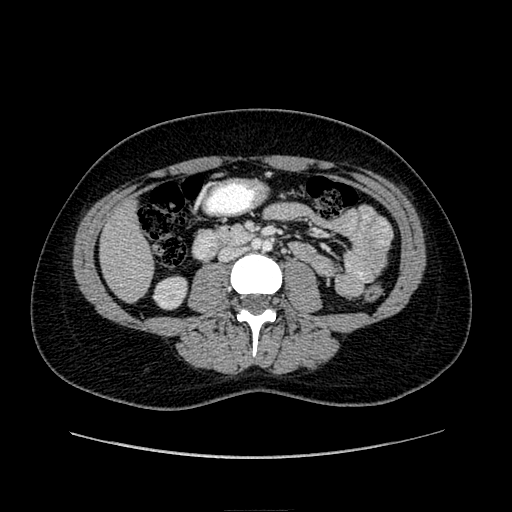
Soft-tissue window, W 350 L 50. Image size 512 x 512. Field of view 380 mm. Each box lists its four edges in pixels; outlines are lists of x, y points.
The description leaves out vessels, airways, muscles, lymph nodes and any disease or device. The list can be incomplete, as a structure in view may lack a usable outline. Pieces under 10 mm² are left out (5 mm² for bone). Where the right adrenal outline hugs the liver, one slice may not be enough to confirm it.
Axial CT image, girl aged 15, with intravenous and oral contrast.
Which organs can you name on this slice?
Liver, stomach, duodenum, small intestine, large intestine and right kidney.
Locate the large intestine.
Outline (195, 173) (203, 175) (204, 183) (185, 219) (183, 235) (188, 248) (187, 259) (178, 267) (167, 267) (156, 258) (153, 244) (140, 223) (138, 206) (153, 186) (166, 180); left=305, top=175, right=359, bottom=219; left=365, top=284, right=384, bottom=303; 32.2 cm².
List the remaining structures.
Liver: outline (128, 200) (137, 201) (137, 222) (154, 263) (153, 275) (147, 291) (134, 302) (122, 300) (109, 287) (102, 272) (99, 255) (100, 237) (106, 222) (119, 206); 22.0 cm²
Stomach: left=200, top=178, right=270, bottom=217; 11.6 cm²
Duodenum: left=192, top=224, right=251, bottom=261; 7.9 cm²
Small intestine: outline (279, 202) (302, 204) (324, 221) (333, 221) (352, 208) (366, 204) (385, 218) (393, 229) (386, 268) (364, 286) (359, 297) (347, 299) (340, 296) (332, 278) (299, 260) (287, 245) (290, 241) (304, 242) (342, 265) (344, 254) (352, 248) (350, 240) (340, 233) (306, 221) (263, 219) (265, 206); 32.7 cm²
Right kidney: left=154, top=276, right=187, bottom=309; 4.9 cm²
Bones: left=230, top=254, right=281, bottom=294; outline (267, 309) (269, 309) (275, 314) (275, 319) (273, 321) (266, 320) (260, 326) (258, 332) (256, 352) (255, 355) (253, 355) (252, 329) (247, 321) (240, 321) (238, 320) (237, 316) (242, 310) (246, 310) (252, 315) (259, 315)
Skin surface: outline (241, 108) (295, 110) (355, 126) (392, 148) (429, 188) (457, 237) (471, 288) (471, 321) (465, 344) (454, 362) (434, 380) (385, 405) (343, 407) (275, 393) (252, 392) (188, 409) (146, 411) (84, 393) (61, 379) (45, 362) (36, 346) (30, 318) (34, 274) (50, 228) (84, 174) (110, 148) (144, 128) (183, 116)